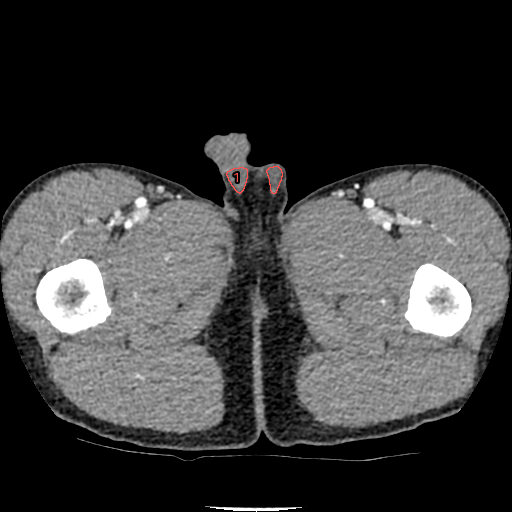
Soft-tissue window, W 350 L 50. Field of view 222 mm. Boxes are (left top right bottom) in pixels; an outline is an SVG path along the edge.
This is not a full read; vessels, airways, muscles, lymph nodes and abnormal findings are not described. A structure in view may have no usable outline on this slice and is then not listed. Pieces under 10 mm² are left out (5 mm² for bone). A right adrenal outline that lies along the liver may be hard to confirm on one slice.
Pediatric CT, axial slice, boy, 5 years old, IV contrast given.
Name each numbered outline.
1: gonads
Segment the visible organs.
- Gonads: (226 167 247 193); (266 166 282 193)
- Bone: outline M77 259H87L97 266L110 313L102 322L94 326L69 333L59 330L40 311L36 290L49 271Z; outline M427 263L438 267L456 279L470 297L471 311L468 319L449 336L414 329L405 316L415 273L420 266Z
- Body surface (skin): outline M227 134L241 137L261 162L282 164L287 172V184L296 194L311 192L373 168L429 164L472 178L499 203L510 217L511 272L507 299L510 304L481 375L455 411L401 433L336 446L284 447L262 443L234 450L186 452L146 448L100 437L70 423L50 406L26 367L1 304L4 300L0 272L1 214L19 192L39 176L62 166L80 163L130 166L200 194H214L220 181L209 147L213 140Z